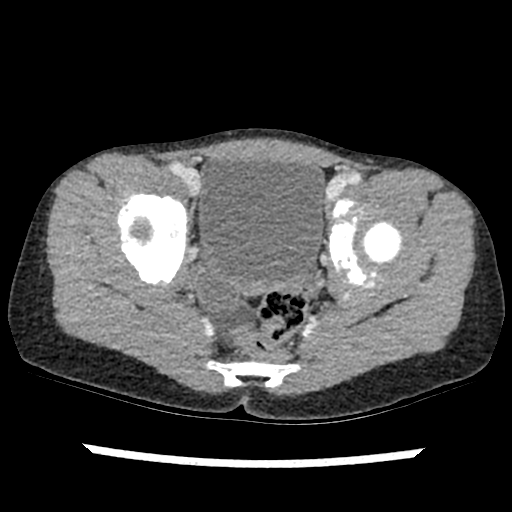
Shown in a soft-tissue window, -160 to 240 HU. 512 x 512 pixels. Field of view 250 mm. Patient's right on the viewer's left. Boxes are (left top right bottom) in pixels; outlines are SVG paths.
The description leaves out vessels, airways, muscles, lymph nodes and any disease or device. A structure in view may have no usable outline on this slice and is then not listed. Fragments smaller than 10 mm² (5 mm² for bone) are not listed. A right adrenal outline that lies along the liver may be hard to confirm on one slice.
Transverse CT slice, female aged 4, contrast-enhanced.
Outlined structures:
- Small bowel: outline M201 259L204 261L206 267L211 273L235 287L244 301L240 309L232 313L219 316L210 315L203 311L196 297L193 277L196 264Z
- Large bowel: outline M310 274H314L317 278L316 287L299 331L295 336L285 341L277 342L272 340L263 333L258 325L256 318L258 304L268 291L290 287Z
- Bladder: outline M210 157L277 158L308 162L321 168L325 178L321 240L313 266L299 280L282 287L249 286L228 281L208 267L200 241L199 200L202 165Z
- Rectum: (233 327 294 364)
- Uterus with cervix: (237 286 267 295)
- Head of the left femur: (362 223 402 263)
- Remaining bones: outline M141 193L161 198L169 196L178 201L185 210L183 258L168 282L160 280L154 284L141 279L121 248L123 242L121 228L117 222L118 215L132 195Z; outline M210 361L220 364L244 362L277 365L296 364L299 368L286 374L282 378L281 382L273 387L267 386L265 384L270 379L269 376L258 374H237L235 377L241 383L239 385L231 386L224 383V376L220 372L216 369H211L208 367L207 364Z; outline M354 217L357 219L355 222V230L352 236L351 248L356 257L357 265L366 277L362 284H355L350 282L347 276L350 270L349 268H344L341 266L337 269L336 268L331 259L329 248L332 227L335 224H342L344 222H348L351 224Z; (333 200 353 217)
- Body surface (skin): outline M245 128L289 130L352 150L409 160L438 173L471 200L491 237L504 295V312L495 343L477 372L461 381L365 413L287 423L241 412L207 413L149 403L53 375L26 360L12 331L9 295L28 228L41 198L54 180L80 160L109 148L171 142Z